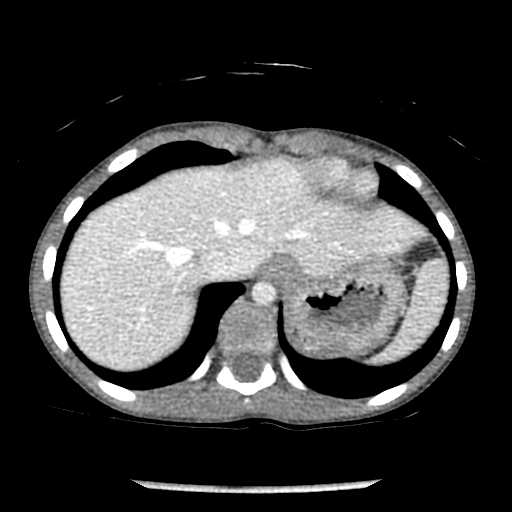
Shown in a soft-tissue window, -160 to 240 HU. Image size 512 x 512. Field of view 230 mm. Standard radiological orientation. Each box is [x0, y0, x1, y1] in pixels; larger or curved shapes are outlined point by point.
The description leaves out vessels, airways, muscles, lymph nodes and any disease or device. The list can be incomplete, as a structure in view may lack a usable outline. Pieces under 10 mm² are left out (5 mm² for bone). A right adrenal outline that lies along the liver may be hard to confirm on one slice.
Axial CT, 6 y, girl, with intravenous and oral contrast.
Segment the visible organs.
Vertebral canal at outline 244,353 254,354 259,361 259,375 252,381 240,381 236,379 232,374 231,368 234,360. Right lung: outline 173,142 198,142 216,150 226,150 229,158 220,163 195,163 171,167 96,205 84,215 73,230 56,274 58,252 72,219 84,203 115,174 149,152; outline 213,284 240,284 243,290 221,313 213,342 199,364 187,376 171,383 140,389 109,381 93,369 93,366 98,366 118,374 138,374 151,370 172,357 186,343 196,321 200,298 204,290. The left lung is at outline 452,287 454,299 451,319 437,350 410,377 377,393 360,397 342,397 314,389 298,376 281,344 282,336 295,353 309,360 347,360 365,368 385,368 398,364 420,350 434,334 450,302; outline 378,165 384,166 395,173 419,195 443,233 447,241 447,249 424,222 402,207 392,203 380,195 381,176 377,167. Heart: outline 336,159 344,160 352,164 373,170 378,177 377,191 370,196 360,196 340,191 329,186 325,176 326,168 330,162. Esophagus: outline 279,255 289,256 295,260 300,265 304,274 303,277 297,283 288,288 276,286 266,279 261,279 258,275 258,271 261,267 268,261. Liver: outline 268,156 284,158 330,198 356,204 394,206 419,222 429,232 428,238 394,257 361,263 336,273 307,277 292,255 279,252 249,278 201,284 197,307 181,344 171,355 143,368 113,369 81,352 68,331 60,303 63,264 78,225 104,204 169,170. Spleen at outline 429,260 442,261 448,274 445,303 435,327 425,341 411,353 395,361 375,364 373,361 388,347 400,329 419,271 423,264. The stomach is at outline 380,259 390,260 398,267 406,291 405,311 384,343 375,351 361,356 315,358 297,351 285,333 286,293 318,276. Bone at [43, 247, 55, 279]; [46, 312, 66, 350]; [63, 197, 83, 221]; [99, 381, 134, 400]; [109, 150, 135, 171]; [193, 359, 208, 378]; outline 267,364 271,367 275,375 275,379 268,386 259,389 252,394 243,394 235,389 227,388 217,380 218,374 224,368 227,368 233,378 238,382 253,383 261,377 262,372; [282, 358, 301, 387]; [370, 385, 405, 405]; [397, 165, 420, 187]; [437, 213, 453, 238]; [442, 319, 459, 350]; [456, 262, 466, 288]. The body surface (skin) is at outline 200,121 230,122 266,130 325,128 356,134 401,155 434,187 455,219 467,247 473,271 473,301 469,322 457,350 417,395 385,413 333,424 293,425 248,420 180,425 135,417 109,407 78,384 54,359 37,330 29,296 34,251 50,217 75,185 131,140 161,126.